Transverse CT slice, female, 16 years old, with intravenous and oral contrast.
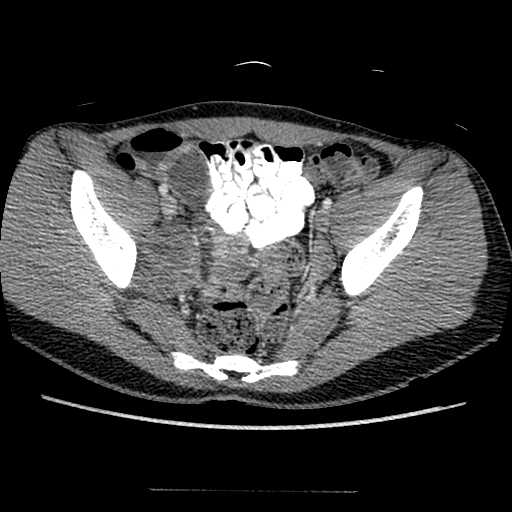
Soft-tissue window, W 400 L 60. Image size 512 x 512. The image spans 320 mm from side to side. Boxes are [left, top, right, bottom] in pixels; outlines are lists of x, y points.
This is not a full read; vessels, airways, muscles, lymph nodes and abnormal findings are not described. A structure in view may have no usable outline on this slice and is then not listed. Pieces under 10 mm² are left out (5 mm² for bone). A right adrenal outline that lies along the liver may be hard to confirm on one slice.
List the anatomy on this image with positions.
Large bowel at outline 158,127 178,133 203,158 209,174 210,188 201,203 186,203 162,178 126,171 116,163 114,152 120,144 144,130; outline 284,239 299,242 307,253 307,261 304,268 290,280 289,313 284,332 281,339 272,344 264,337 255,312 246,303 235,297 217,297 201,302 200,295 210,283 229,276 238,268 240,254 245,249 249,248 257,253; [312, 142, 379, 188]. Small bowel at outline 230,139 302,148 302,173 313,187 315,199 305,208 303,225 298,233 254,248 243,233 236,236 226,234 206,214 203,208 213,193 212,176 205,156 190,141. Rectum at outline 217,300 232,300 248,307 256,320 262,341 261,348 257,353 250,355 219,353 207,349 201,343 196,330 196,318 205,305. The bone is at outline 76,170 90,177 93,190 104,210 127,232 135,244 135,264 130,281 125,287 118,287 105,274 77,230 70,206 72,178; outline 174,352 187,354 199,362 211,365 214,363 216,357 223,355 242,355 253,360 262,367 289,360 294,360 297,364 295,366 296,371 292,375 274,374 254,382 246,382 242,379 250,373 248,371 221,368 219,370 227,377 219,380 201,368 180,369 174,364; outline 417,186 421,188 422,197 417,225 411,239 401,253 398,253 362,292 355,295 349,294 341,279 345,257 356,244 371,235 389,218 409,189. Body surface (skin): outline 213,100 293,106 392,136 442,144 461,155 485,182 510,236 510,297 495,338 452,365 404,387 370,399 320,409 273,409 238,403 165,403 143,399 86,379 21,343 12,331 1,298 0,229 10,184 30,138 53,124 114,122.